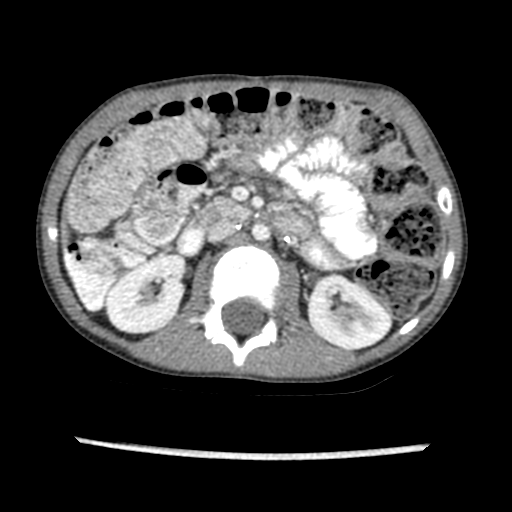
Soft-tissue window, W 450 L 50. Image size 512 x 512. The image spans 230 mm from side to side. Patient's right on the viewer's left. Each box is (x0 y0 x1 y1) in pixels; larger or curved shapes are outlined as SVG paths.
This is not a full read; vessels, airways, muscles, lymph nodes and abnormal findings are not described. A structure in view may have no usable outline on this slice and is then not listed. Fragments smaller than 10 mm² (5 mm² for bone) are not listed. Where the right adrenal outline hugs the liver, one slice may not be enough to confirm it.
CT, axial slice, male aged 6, IV and oral contrast given.
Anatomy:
[{"structure": "spinal canal", "location": ["(223 304 262 333)"]},
{"structure": "liver", "location": ["(61 204 69 250)"]},
{"structure": "pancreas", "location": ["outline M217 196H225L237 204L251 210L253 214L245 220H237L230 218L226 216L218 206L215 200V197Z"]},
{"structure": "duodenum", "location": ["outline M211 203L214 204L219 210L220 216L207 227L204 234V241L200 249L192 256H184L178 253L175 249V243L180 231L195 214Z", "(269 210 310 237)"]},
{"structure": "small intestine", "location": ["outline M283 130H291L308 139L333 137L369 167L364 192L376 224L377 245L371 254L348 269L324 271L303 258L298 247L316 233V218L286 194L281 182L241 173L226 163V157L232 152L271 138Z"]},
{"structure": "large intestine", "location": ["outline M248 85L374 108L396 126L407 152L426 168L432 179L431 194L445 233V252L437 268L433 292L421 301L412 316L397 320L382 300L354 277L356 265L375 256L380 249V225L369 198L372 165L359 157L338 135L304 136L290 127L276 128L266 137L229 141L210 148L201 159L207 173L206 184L189 206L175 236L150 256L117 273L103 294L99 310L90 312L86 309L63 257L75 237L68 220L66 195L90 147L105 132L151 106Z"]},
{"structure": "right kidney", "location": ["outline M169 254L182 257L186 265L180 277L184 289L173 317L158 329L143 333L126 332L115 327L105 307L110 288L131 270Z"]},
{"structure": "left kidney", "location": ["outline M330 274H339L353 281L388 312L391 325L381 339L365 347L347 349L333 345L315 331L308 316V302L318 281Z"]},
{"structure": "bones", "location": ["(48 227 56 239)", "outline M248 245L267 254L277 268L278 285L273 291L274 303L268 308L254 297H237L221 307L222 325L240 348L250 338L260 334L270 320L275 324L276 335L273 342L254 348L246 355L241 365H236L233 354L224 344H213L205 336L206 328L203 322L190 320H200L214 303L210 289L214 268L220 258L233 248Z", "(400 318 417 334)", "(437 187 451 214)", "(443 251 454 278)"]},
{"structure": "skin surface", "location": ["outline M208 74L249 79L313 75L375 82L401 93L422 115L437 139L459 189L467 230V256L461 281L448 307L409 348L376 368L328 383L282 384L181 377L144 369L102 349L76 331L59 312L40 274L36 218L46 176L60 148L88 115L119 92L147 82Z"]}]